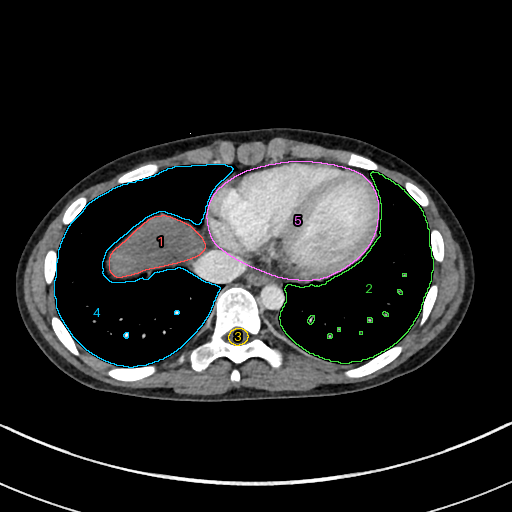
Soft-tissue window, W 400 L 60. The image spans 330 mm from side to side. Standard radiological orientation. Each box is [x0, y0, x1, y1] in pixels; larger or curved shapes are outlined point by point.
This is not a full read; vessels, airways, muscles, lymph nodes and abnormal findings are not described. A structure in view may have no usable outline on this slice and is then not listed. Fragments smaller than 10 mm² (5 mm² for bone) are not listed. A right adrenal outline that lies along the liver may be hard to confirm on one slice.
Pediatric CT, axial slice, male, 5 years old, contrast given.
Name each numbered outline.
1: liver
2: left lung
3: spinal canal
4: right lung
5: heart
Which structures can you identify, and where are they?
Right lung at outline 206,164 225,164 233,169 212,191 201,222 195,224 164,211 146,217 106,251 102,272 112,282 124,282 142,277 147,279 157,271 183,268 220,287 208,316 180,348 158,361 128,367 97,357 72,336 56,308 56,262 68,226 89,202 112,188 174,166; 84.0 cm². Liver at outline 161,215 170,216 190,225 202,237 205,243 204,250 199,255 184,261 122,277 114,276 109,270 109,257 112,251 148,219; 15.9 cm². Heart: outline 288,161 321,162 349,168 362,174 375,190 378,219 370,244 356,260 327,277 298,280 271,275 230,256 210,236 206,214 209,202 219,187 246,170; 68.0 cm². Spinal canal at [228, 328, 248, 345]. Esophagus at [247, 274, 268, 285]. The left lung is at outline 372,171 398,184 423,211 429,229 433,270 421,309 408,331 373,357 340,363 309,353 296,344 283,330 279,316 286,301 284,288 287,284 300,287 324,284 360,261 380,235 381,204 370,175; 62.4 cm². The bones are at [44, 251, 55, 282]; outline 53,318 57,318 68,332 75,345 77,354 70,351 56,335 52,326; outline 79,198 84,198 85,204 72,220 68,223 65,223 63,221 63,216 66,210 72,203; [109, 366, 154, 381]; outline 150,164 156,167 155,171 150,175 134,179 131,181 120,182 118,180 123,175; outline 231,288 241,288 252,296 257,307 259,329 256,333 252,333 235,325 224,333 220,337 221,339 226,343 238,346 258,339 278,354 280,358 278,366 273,366 267,359 260,356 252,356 243,361 235,362 224,355 216,357 200,371 192,367 192,353 212,341 218,317 216,307 218,299; [231, 370, 239, 381]; outline 395,347 401,348 398,355 389,363 379,369 359,377 351,377 346,373 350,370 365,365 376,357; outline 352,154 369,160 376,167 374,169 367,169 356,165 351,165 348,162; outline 407,183 413,184 425,195 428,201 426,205 420,204 410,194 406,188; outline 433,286 437,288 436,298 427,317 422,323 424,301 428,292; [431, 230, 444, 261]. Skin surface at outline 265,128 312,130 361,140 407,163 437,191 467,238 474,268 469,305 449,340 421,366 381,385 319,397 239,401 153,399 95,389 61,370 29,333 16,296 20,257 30,236 48,212 89,174 126,154 192,136.